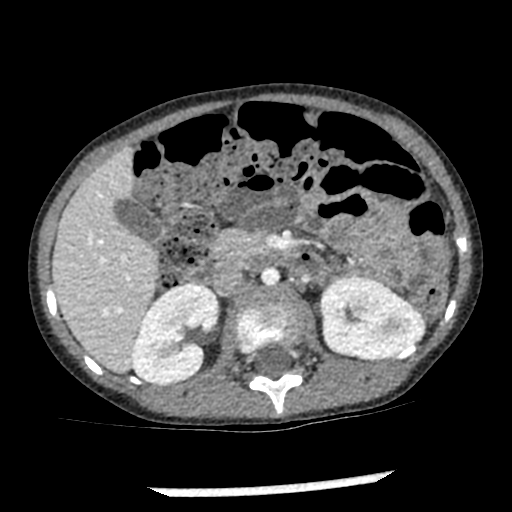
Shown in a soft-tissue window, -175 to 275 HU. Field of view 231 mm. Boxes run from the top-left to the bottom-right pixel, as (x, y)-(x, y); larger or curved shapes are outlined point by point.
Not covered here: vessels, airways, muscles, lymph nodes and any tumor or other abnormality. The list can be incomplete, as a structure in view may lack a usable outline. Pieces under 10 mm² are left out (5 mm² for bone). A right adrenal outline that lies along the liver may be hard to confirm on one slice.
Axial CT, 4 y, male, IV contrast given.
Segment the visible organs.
Liver: outline (128, 147) (131, 148) (131, 193) (116, 197) (111, 203) (110, 213) (124, 230) (151, 247) (155, 254) (156, 279) (133, 339) (130, 367) (126, 372) (116, 373) (100, 363) (66, 323) (56, 296) (52, 260) (60, 219) (76, 190) (108, 159); 29.7 cm²
Gallbladder: outline (121, 197) (130, 198) (136, 201) (158, 221) (162, 227) (162, 232) (155, 241) (145, 241) (118, 222) (112, 212) (112, 205) (115, 200); 2.9 cm²
Large intestine: outline (252, 99) (334, 108) (377, 122) (415, 156) (427, 177) (428, 192) (417, 200) (364, 190) (327, 198) (318, 191) (320, 171) (315, 167) (311, 167) (299, 181) (290, 184) (279, 184) (269, 173) (258, 172) (239, 179) (219, 201) (220, 227) (212, 246) (214, 253) (195, 267) (188, 282) (158, 291) (158, 254) (152, 244) (161, 238) (164, 226) (132, 195) (134, 148) (149, 135) (176, 122); outline (433, 278) (440, 278) (446, 281) (448, 287) (448, 296) (442, 313) (429, 326) (427, 325) (424, 316) (407, 299) (407, 297) (420, 284); 56.6 cm²
Right kidney: outline (194, 283) (210, 289) (219, 305) (215, 316) (205, 318) (182, 340) (183, 344) (193, 342) (201, 348) (201, 365) (192, 375) (178, 383) (151, 383) (138, 376) (133, 368) (132, 351) (142, 320) (148, 309) (170, 290); 12.0 cm²
Duodenum: (191, 260)-(212, 284); outline (298, 248) (310, 249) (321, 258) (321, 267) (315, 275) (311, 276) (305, 274) (296, 274) (284, 266) (278, 264) (249, 271) (243, 268) (245, 260) (251, 256) (268, 255) (276, 251) (291, 251); 3.7 cm²
Pancreas: outline (230, 228) (244, 231) (260, 232) (265, 239) (264, 251) (262, 253) (253, 253) (244, 257) (232, 259) (221, 258) (216, 252) (215, 243) (220, 233); 2.6 cm²
Small intestine: outline (312, 169) (318, 171) (315, 190) (320, 198) (326, 200) (355, 192) (408, 202) (436, 196) (447, 217) (450, 243) (447, 276) (427, 277) (404, 295) (358, 273) (344, 274) (315, 288) (313, 281) (332, 251) (320, 238) (298, 229) (263, 231) (223, 224) (220, 204) (240, 181) (266, 174) (280, 186) (292, 186); 31.6 cm²
Spinal canal: outline (268, 348) (283, 349) (290, 358) (290, 364) (286, 371) (277, 377) (267, 377) (261, 374) (256, 369) (255, 366) (256, 354) (259, 351)
Left kidney: outline (346, 276) (378, 282) (403, 299) (423, 318) (421, 338) (384, 359) (362, 359) (334, 352) (324, 340) (321, 299) (327, 286); 13.5 cm²
Bones: (46, 290)-(56, 315); (84, 356)-(102, 374); (130, 377)-(140, 383); outline (250, 310) (259, 312) (257, 315) (259, 316) (256, 320) (257, 322) (260, 324) (264, 324) (263, 326) (265, 328) (269, 328) (273, 325) (276, 328) (281, 328) (283, 335) (277, 340) (270, 337) (267, 341) (264, 341) (253, 349) (249, 351) (244, 351) (242, 345) (249, 345) (251, 342) (244, 333) (241, 335) (243, 338) (240, 338) (238, 325) (239, 321) (245, 313) (249, 315) (251, 314); outline (287, 373) (300, 375) (302, 381) (299, 385) (293, 386) (285, 392) (282, 404) (283, 408) (281, 412) (278, 413) (271, 398) (264, 391) (252, 389) (249, 386) (249, 383) (256, 376) (263, 376) (272, 381) (277, 381); (397, 346)-(415, 358); (445, 300)-(455, 320); (456, 237)-(466, 251)
Skin surface: outline (277, 84) (327, 86) (374, 98) (402, 112) (438, 145) (461, 178) (479, 227) (482, 274) (473, 309) (452, 343) (410, 389) (372, 409) (273, 425) (172, 425) (136, 417) (73, 376) (56, 358) (40, 332) (28, 282) (29, 246) (38, 213) (71, 160) (93, 139) (117, 124) (184, 96)